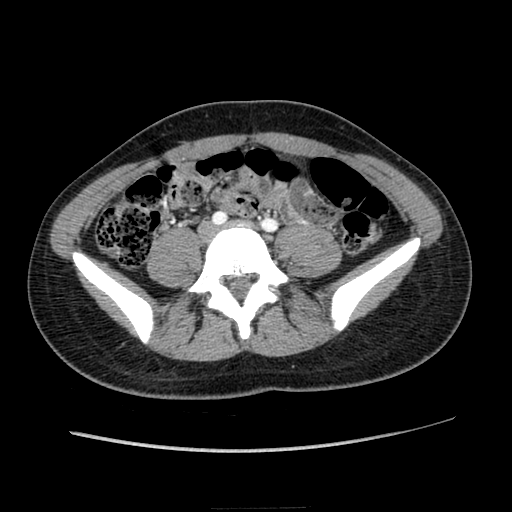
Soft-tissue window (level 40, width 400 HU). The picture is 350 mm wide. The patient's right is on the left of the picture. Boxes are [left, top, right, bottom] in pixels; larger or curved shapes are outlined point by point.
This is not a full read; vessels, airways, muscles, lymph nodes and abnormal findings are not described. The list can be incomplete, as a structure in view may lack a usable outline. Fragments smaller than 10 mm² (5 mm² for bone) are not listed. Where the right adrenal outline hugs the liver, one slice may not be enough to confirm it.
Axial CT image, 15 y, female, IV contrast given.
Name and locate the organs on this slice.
Large intestine: outline 147,172 155,175 163,185 163,196 159,206 162,221 155,232 147,260 138,267 124,269 112,257 98,249 94,228 104,208 117,202 128,185; outline 239,187 248,187 252,189 259,197 260,207 258,212 253,217 242,217 237,214 225,211 221,207 221,204 226,196; outline 281,159 288,159 297,166 299,169 299,175 295,179 288,182 282,182 276,180 273,177 271,172 272,167 276,162; outline 313,155 329,155 343,160 371,180 389,200 389,212 377,222 382,230 381,236 359,253 352,254 344,250 341,242 341,215 310,178 308,159
Small intestine: outline 255,146 272,149 278,155 269,169 274,182 288,184 305,179 312,190 337,212 336,221 326,226 305,220 287,224 276,209 264,206 257,191 249,185 235,187 218,204 207,198 201,205 173,209 168,202 168,186 154,171 164,163 186,162 234,148 247,150
Bones: outline 75,252 86,257 120,285 146,301 152,312 152,328 147,341 142,341 133,324 118,305 81,272 73,259 73,254; outline 232,227 249,228 258,234 270,258 287,278 276,286 268,285 276,299 263,303 256,310 249,323 249,335 245,339 241,337 233,318 208,305 211,297 208,290 189,290 203,270 206,252 212,240 222,230 with a hole 250,272 257,272 260,277 250,288 244,305 240,307 219,282 219,277 224,274 240,275; outline 415,238 419,239 419,245 414,253 404,263 392,270 369,289 355,306 344,327 340,330 337,329 334,326 335,320 332,317 332,299 338,288 371,269
Skin surface: outline 226,100 289,100 329,110 368,132 436,184 453,209 465,236 471,261 471,288 459,325 435,354 393,377 345,389 267,391 230,399 171,400 140,397 104,387 77,373 52,350 30,309 28,268 38,230 53,201 81,174 151,124 192,106